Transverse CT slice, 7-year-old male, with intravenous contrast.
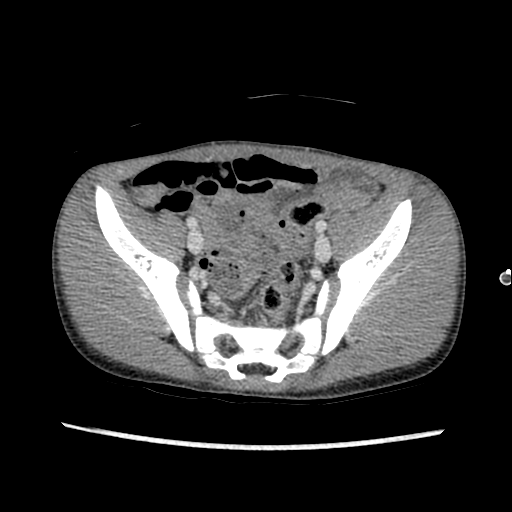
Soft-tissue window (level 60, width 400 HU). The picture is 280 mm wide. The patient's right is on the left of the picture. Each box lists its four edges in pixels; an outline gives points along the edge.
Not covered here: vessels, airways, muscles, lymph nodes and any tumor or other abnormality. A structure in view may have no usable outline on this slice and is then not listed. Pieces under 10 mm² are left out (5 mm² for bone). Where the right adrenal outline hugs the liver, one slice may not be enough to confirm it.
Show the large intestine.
Outline (285, 259) (293, 259) (300, 265) (302, 282) (300, 289) (293, 297) (289, 312) (283, 320) (277, 322) (270, 319) (262, 310) (260, 305) (260, 292) (262, 286) (279, 262); outline (305, 197) (318, 197) (324, 199) (329, 205) (329, 210) (327, 215) (318, 219) (313, 224) (310, 245) (306, 249) (300, 250) (296, 249) (291, 244) (290, 238) (292, 235) (292, 226) (286, 216) (286, 210) (292, 203); about 10.0 cm² on this slice.
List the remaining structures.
Small intestine: outline (251, 153) (264, 153) (307, 167) (354, 168) (374, 178) (378, 191) (370, 202) (348, 211) (335, 210) (329, 200) (318, 193) (307, 193) (292, 201) (284, 214) (289, 228) (289, 243) (300, 253) (281, 258) (247, 297) (230, 302) (211, 288) (208, 277) (196, 262) (206, 245) (200, 220) (192, 214) (144, 211) (129, 198) (126, 183) (140, 169) (167, 158) (228, 159); about 53.8 cm² on this slice
Skeleton: outline (98, 187) (110, 195) (119, 217) (129, 232) (147, 250) (172, 262) (179, 270) (175, 287) (187, 311) (192, 350) (178, 341) (158, 310) (152, 293) (147, 293) (149, 291) (147, 283) (113, 250) (105, 238) (95, 205); left=188, top=281, right=201, bottom=314; outline (199, 316) (209, 317) (235, 328) (282, 330) (284, 336) (274, 352) (287, 360) (300, 353) (305, 343) (304, 335) (296, 326) (299, 327) (307, 319) (317, 317) (321, 322) (320, 346) (311, 355) (314, 356) (313, 362) (305, 371) (286, 374) (279, 382) (265, 378) (274, 374) (277, 367) (261, 361) (239, 363) (236, 368) (245, 376) (233, 379) (225, 369) (209, 367) (203, 358) (204, 354) (198, 351) (195, 319) with a hole (225, 332) (234, 337) (244, 350) (243, 353) (223, 358) (214, 350) (212, 339); left=316, top=281, right=328, bottom=314; outline (408, 199) (411, 205) (411, 221) (402, 248) (362, 300) (347, 331) (331, 350) (323, 354) (327, 321) (340, 291) (341, 284) (337, 274) (340, 266) (365, 249) (381, 233) (399, 203)
Outer skin contour: outline (225, 140) (307, 146) (382, 162) (422, 174) (443, 191) (461, 228) (466, 277) (459, 330) (453, 346) (438, 367) (418, 379) (374, 391) (334, 399) (294, 401) (221, 395) (123, 379) (98, 369) (79, 353) (62, 324) (52, 278) (54, 228) (73, 184) (83, 173) (99, 164) (165, 156) (196, 144)